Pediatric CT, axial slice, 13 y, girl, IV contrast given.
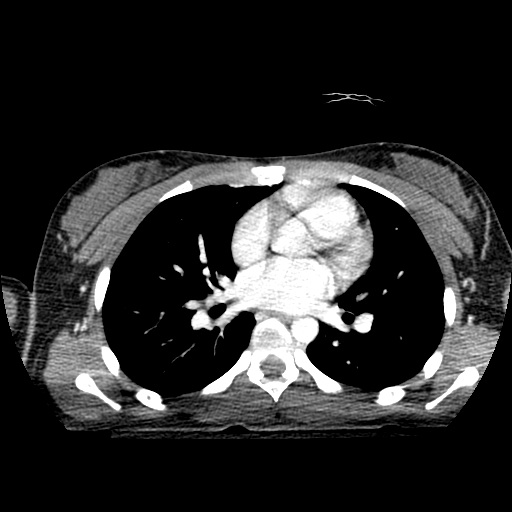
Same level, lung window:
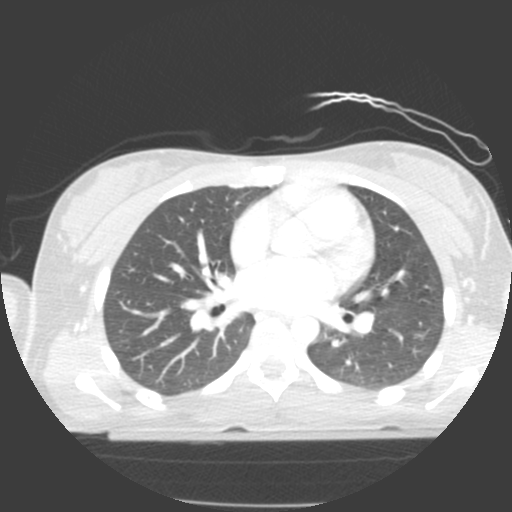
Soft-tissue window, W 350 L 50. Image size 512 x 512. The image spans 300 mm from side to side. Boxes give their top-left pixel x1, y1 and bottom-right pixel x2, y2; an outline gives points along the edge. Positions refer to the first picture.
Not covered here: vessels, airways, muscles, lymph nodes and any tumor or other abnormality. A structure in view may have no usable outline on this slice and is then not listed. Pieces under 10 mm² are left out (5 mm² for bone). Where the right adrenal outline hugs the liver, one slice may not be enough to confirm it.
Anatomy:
[{"structure": "right breast", "location": ["outline [144, 159, 169, 160, 181, 167, 172, 176, 120, 202, 79, 247, 72, 247, 66, 241, 60, 224, 64, 212, 77, 192, 104, 167]"]},
{"structure": "right lung", "location": ["outline [208, 186, 266, 187, 270, 191, 249, 204, 233, 222, 229, 239, 229, 253, 235, 269, 232, 275, 209, 264, 204, 236, 200, 231, 197, 234, 201, 277, 209, 290, 198, 298, 186, 299, 180, 306, 191, 312, 189, 326, 193, 332, 217, 332, 213, 341, 214, 356, 218, 339, 224, 338, 226, 327, 235, 319, 248, 313, 254, 323, 247, 344, 227, 370, 196, 389, 164, 395, 135, 381, 122, 368, 106, 335, 104, 301, 112, 270, 144, 220, 166, 200] with a hole [171, 263, 179, 264, 185, 275, 181, 277, 175, 272] with a hole [162, 309, 167, 311, 164, 318, 145, 335, 143, 332, 157, 320, 153, 314] with a hole [196, 340, 196, 345, 182, 359, 170, 362]", "x1=216 y1=307 x2=222 y2=312"]},
{"structure": "heart", "location": ["outline [287, 184, 311, 191, 325, 188, 345, 190, 363, 208, 371, 227, 372, 256, 368, 267, 317, 315, 295, 316, 274, 310, 246, 309, 239, 304, 234, 293, 234, 282, 240, 270, 231, 250, 236, 222, 255, 204]"]},
{"structure": "vertebral canal", "location": ["x1=262 y1=355 x2=285 y2=375"]},
{"structure": "esophagus", "location": ["x1=267 y1=312 x2=291 y2=322"]},
{"structure": "left lung", "location": ["outline [351, 186, 376, 192, 407, 214, 427, 245, 443, 286, 443, 327, 434, 349, 409, 377, 374, 388, 336, 379, 316, 366, 308, 355, 308, 347, 321, 338, 328, 339, 330, 330, 363, 337, 372, 330, 374, 323, 375, 315, 371, 311, 356, 313, 341, 305, 342, 298, 367, 276, 375, 255, 372, 221, 364, 206, 349, 190] with a hole [401, 269, 405, 271, 402, 279, 393, 280, 392, 277] with a hole [366, 289, 371, 291, 367, 300, 357, 303, 352, 299, 356, 293] with a hole [330, 337, 344, 337, 346, 341, 333, 348]"]},
{"structure": "left breast", "location": ["outline [387, 151, 422, 156, 439, 162, 452, 170, 463, 182, 475, 202, 477, 214, 474, 220, 468, 222, 461, 219, 444, 202, 423, 188, 406, 179, 383, 172, 379, 168, 379, 161]"]},
{"structure": "bone", "location": ["outline [81, 373, 88, 374, 94, 381, 97, 388, 108, 399, 117, 404, 119, 408, 115, 409, 99, 396, 80, 389, 76, 385, 75, 380]", "x1=94 y1=268 x2=109 y2=309", "outline [103, 346, 107, 347, 113, 353, 117, 360, 117, 375, 113, 374, 108, 369, 103, 360, 101, 353, 101, 349]", "x1=136 y1=389 x2=164 y2=409", "outline [187, 181, 190, 183, 191, 189, 160, 200, 166, 193]", "outline [272, 318, 280, 322, 290, 345, 304, 354, 319, 371, 335, 381, 340, 388, 333, 392, 324, 391, 311, 374, 297, 364, 295, 366, 298, 370, 297, 377, 287, 385, 277, 400, 249, 379, 246, 368, 236, 374, 221, 391, 203, 393, 204, 389, 226, 373, 245, 351, 254, 350, 253, 340, 257, 325] with a hole [270, 353, 279, 357, 286, 365, 282, 374, 286, 380, 284, 382, 262, 383, 264, 378, 258, 367, 259, 363]", "x1=252 y1=166 x2=285 y2=185", "outline [353, 175, 367, 180, 387, 190, 399, 198, 403, 205, 369, 187, 351, 183, 350, 179]", "x1=377 y1=386 x2=404 y2=405", "x1=424 y1=352 x2=442 y2=378", "outline [471, 366, 474, 367, 478, 372, 478, 377, 474, 383, 471, 385, 461, 385, 457, 387, 442, 398, 434, 406, 429, 409, 426, 408, 426, 405, 428, 403, 442, 395, 453, 384, 457, 377, 464, 370, 464, 368]", "x1=444 y1=288 x2=456 y2=324"]},
{"structure": "body surface (skin)", "location": ["outline [374, 142, 422, 146, 463, 167, 489, 197, 511, 246, 511, 282, 495, 346, 467, 400, 444, 427, 69, 428, 57, 417, 20, 356, 10, 328, 1, 282, 6, 276, 25, 282, 32, 278, 52, 211, 77, 179, 119, 156, 150, 150, 263, 157, 309, 154]"]}]